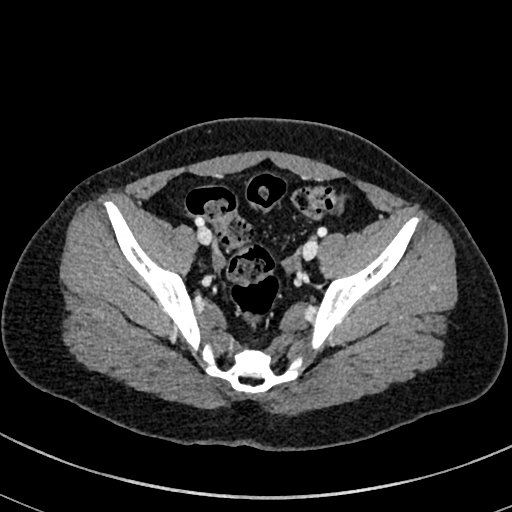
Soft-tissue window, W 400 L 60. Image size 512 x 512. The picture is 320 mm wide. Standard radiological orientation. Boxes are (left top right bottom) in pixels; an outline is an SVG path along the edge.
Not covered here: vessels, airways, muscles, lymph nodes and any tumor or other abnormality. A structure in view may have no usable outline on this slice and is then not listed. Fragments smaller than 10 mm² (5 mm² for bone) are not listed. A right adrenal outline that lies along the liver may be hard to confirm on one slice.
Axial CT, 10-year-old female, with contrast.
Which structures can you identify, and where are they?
| Structure | Location |
|---|---|
| Large intestine | outline M207 184H221L235 193L239 214L252 224L259 241L274 257L280 292L270 311L255 327L248 325L232 302L225 274L230 255L214 227L205 217L189 215L184 207L183 198L188 189Z; (244 171 288 212); (290 184 345 220) |
| Gonads (ovaries) | (211 240 226 271); (281 255 301 274) |
| Skeleton | outline M108 201L118 209L144 253L158 267L180 277L199 330V343L196 349L185 338L173 319L164 310L149 284L121 250L105 205Z; outline M207 345L211 351L214 365L221 372L230 370L236 363L235 356L245 350L259 351L269 356L270 360L268 366L275 376L283 375L296 360L300 359L301 363L296 368L297 375L293 379L274 384L261 392L240 391L235 389L228 380L217 375H210L206 371L209 364L204 359L203 351Z with a hole M241 374L260 375L265 381L261 385L255 387L247 386L241 384L237 380V377Z; outline M412 218L418 220L397 263L382 279L355 301L341 321L315 348L312 345L315 320L330 284L334 280L353 275L367 267Z |
| Outer skin contour | outline M234 117L306 120L353 132L389 154L455 211L489 265L510 321V346L503 365L482 395L459 407L364 441L306 453H269L246 446L178 445L134 433L36 388L13 367L1 349V298L24 248L61 202L88 177L178 130L209 120Z |